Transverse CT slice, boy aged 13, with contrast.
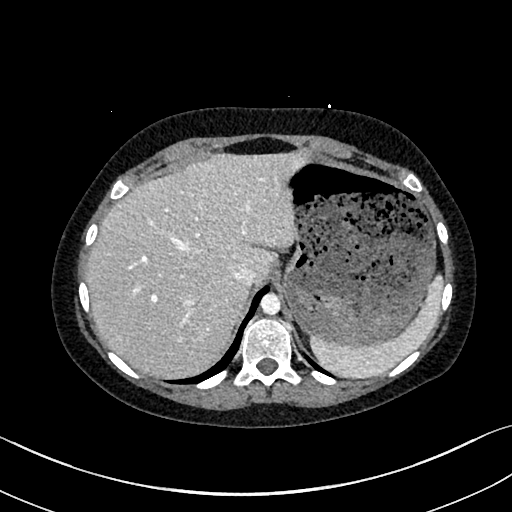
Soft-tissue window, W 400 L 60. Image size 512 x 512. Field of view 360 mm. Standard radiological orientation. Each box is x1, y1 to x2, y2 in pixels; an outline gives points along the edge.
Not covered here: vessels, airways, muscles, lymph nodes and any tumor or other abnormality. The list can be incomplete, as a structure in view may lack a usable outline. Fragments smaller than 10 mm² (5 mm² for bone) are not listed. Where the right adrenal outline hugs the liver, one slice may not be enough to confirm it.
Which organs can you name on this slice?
Liver, right lung, spinal canal, stomach and spleen.
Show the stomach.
Outline [308, 160, 338, 164, 391, 181, 415, 193, 427, 210, 435, 237, 433, 273, 417, 312, 392, 337, 364, 345, 335, 343, 304, 329, 290, 308, 284, 292, 284, 275, 296, 250, 296, 238, 288, 179].
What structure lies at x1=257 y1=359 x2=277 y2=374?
Spinal canal.
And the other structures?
Liver: outline [280, 153, 299, 153, 303, 157, 286, 178, 293, 241, 290, 246, 277, 250, 270, 270, 253, 284, 219, 357, 203, 371, 181, 378, 144, 373, 120, 357, 98, 328, 88, 287, 90, 256, 107, 214, 134, 188, 198, 160, 224, 154]
Right lung: outline [264, 287, 267, 287, 268, 290, 262, 296, 254, 314, 245, 325, 239, 347, 230, 363, 218, 373, 197, 383, 179, 382, 178, 381, 180, 380, 196, 376, 205, 371, 211, 367, 224, 354, 233, 341, 242, 321, 248, 312, 253, 297, 259, 290]
Spleen: outline [438, 274, 442, 277, 442, 292, 437, 317, 419, 346, 394, 366, 371, 377, 352, 378, 328, 369, 317, 360, 310, 345, 310, 335, 346, 347, 370, 346, 398, 336, 420, 311, 430, 286]
Bones: x1=79 y1=283 x2=89 y2=310; x1=86 y1=225 x2=97 y2=244; outline [110, 353, 115, 354, 137, 375, 137, 377, 134, 377, 122, 371, 110, 359, 108, 355]; x1=111 y1=180 x2=128 y2=198; outline [223, 371, 225, 372, 225, 376, 216, 385, 209, 388, 198, 387, 198, 384, 201, 382]; outline [260, 320, 275, 321, 282, 325, 288, 333, 290, 346, 289, 366, 300, 379, 297, 383, 292, 383, 280, 377, 269, 385, 256, 378, 244, 385, 237, 385, 234, 382, 244, 362, 241, 349, 245, 331, 251, 324] with a hole [263, 357, 271, 357, 278, 363, 277, 369, 268, 376, 262, 374, 255, 366]; x1=312 y1=371 x2=335 y2=384; outline [414, 352, 417, 352, 418, 355, 410, 365, 400, 372, 394, 375, 390, 375, 390, 373, 401, 362]; x1=404 y1=174 x2=421 y2=191; x1=437 y1=223 x2=447 y2=242; x1=442 y1=284 x2=451 y2=309
Skin surface: outline [217, 107, 334, 108, 356, 112, 392, 126, 423, 153, 457, 205, 467, 226, 475, 257, 473, 315, 463, 346, 447, 370, 386, 403, 345, 417, 290, 427, 222, 427, 176, 421, 136, 409, 102, 389, 73, 361, 56, 327, 51, 293, 54, 260, 70, 217, 104, 165, 135, 134, 175, 114]